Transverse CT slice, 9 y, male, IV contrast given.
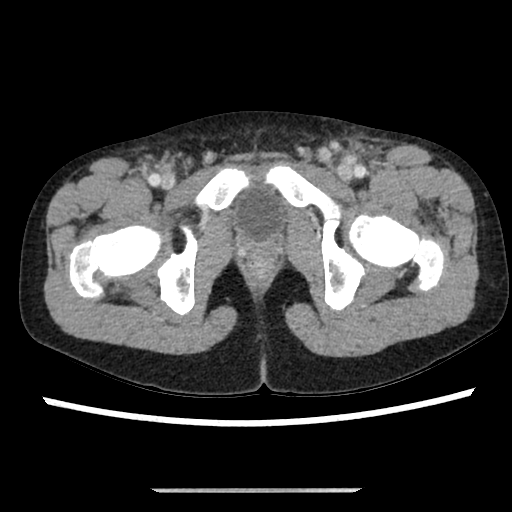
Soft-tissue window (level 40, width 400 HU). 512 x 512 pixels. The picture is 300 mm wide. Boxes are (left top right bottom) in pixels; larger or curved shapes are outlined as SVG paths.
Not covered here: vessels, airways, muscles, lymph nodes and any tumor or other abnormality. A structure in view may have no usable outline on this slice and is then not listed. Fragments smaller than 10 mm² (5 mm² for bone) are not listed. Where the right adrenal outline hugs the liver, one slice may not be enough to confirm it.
On this slice:
[{"structure": "right proximal femur", "location": ["outline M130 226L151 228L160 235L161 243L157 254L141 269L124 275H108L99 268L95 269L91 280L99 283L104 293L96 298L83 297L70 279L69 263L73 248L78 244L91 242L97 236Z"]},
{"structure": "urinary bladder", "location": ["outline M254 184H263L271 187L278 194L284 210V226L281 235L274 242L265 245H255L242 240L234 224L236 198L242 189Z"]},
{"structure": "rectum", "location": ["(245 256 275 286)"]},
{"structure": "left proximal femur", "location": ["outline M363 214L388 216L439 247L444 264L433 288L424 291L416 283L420 265L414 259L395 266H382L367 261L356 252L350 241V230L353 223Z"]},
{"structure": "other bones", "location": ["outline M185 228L190 231L197 243L193 274L194 304L190 310L180 314L174 311L160 297L161 287L158 269L172 254H180L185 249L188 240L184 230Z", "outline M227 168L236 169L243 172L247 178V184L236 193L227 206L221 209L217 210L211 208L207 204H199L196 200L198 194L210 180L222 170Z", "outline M276 166L292 169L325 194L337 207L339 216L333 233L334 241L338 247L360 263L364 271L352 300L341 309H334L324 299L325 275L321 251L323 228L326 222L324 213L314 203L302 207L291 204L274 184L268 182L267 174Z"]},
{"structure": "skin surface", "location": ["outline M245 110L336 118L417 136L460 157L477 174L492 199L510 261V298L494 329L477 343L411 377L368 391L325 397L267 390L237 397L173 395L108 377L35 341L20 314V256L28 216L52 175L71 160L92 150L198 118Z"]}]